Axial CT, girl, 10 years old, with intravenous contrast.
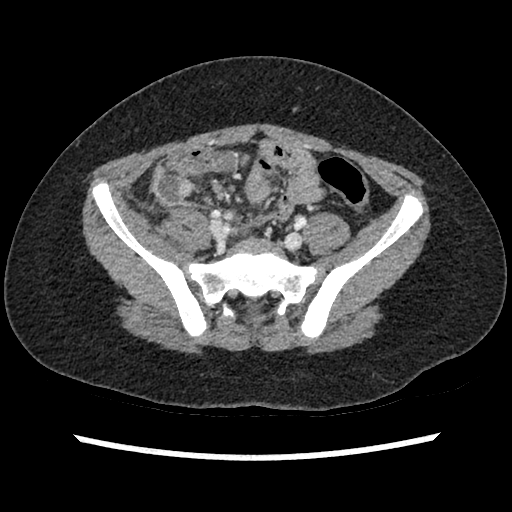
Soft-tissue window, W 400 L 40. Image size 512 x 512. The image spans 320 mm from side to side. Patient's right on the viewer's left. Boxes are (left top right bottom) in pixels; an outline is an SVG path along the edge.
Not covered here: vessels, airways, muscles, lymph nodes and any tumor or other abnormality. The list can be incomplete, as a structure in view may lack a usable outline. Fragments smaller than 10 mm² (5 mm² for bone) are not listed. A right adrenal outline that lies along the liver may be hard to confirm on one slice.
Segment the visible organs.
[{"structure": "small bowel", "location": ["(212 150 250 173)", "outline M263 137L311 153L316 160V175L327 192L319 201L297 205L285 220L275 218L242 234L238 230L242 222L277 209L286 183L287 176L281 171L273 186L255 205L251 206L248 203L244 182Z"]},
{"structure": "large bowel", "location": ["(168 147 215 177)", "(316 155 369 213)"]},
{"structure": "bone", "location": ["outline M100 183L107 184L121 220L136 241L156 257L174 264L182 272L205 321V329L199 335H191L184 326L175 300L162 277L125 243L106 221L92 193V190Z", "outline M238 253L252 255L271 253L299 267H313L316 270L315 278L305 288L302 298L298 302L288 303L282 314L278 313V308L285 298L281 292L273 289L252 296L232 288L227 290L219 301L209 304L203 296L202 287L191 277L190 264H211Z", "(224 307 232 315)", "outline M407 195L413 196L420 203L422 207L421 214L396 240L347 279L332 302L321 332L314 337L307 336L302 331L301 326L309 305L327 275L335 268L356 260L370 250L392 224Z"]},
{"structure": "body surface (skin)", "location": ["outline M234 56L295 58L352 76L404 109L455 159L493 217L509 271L500 312L491 328L471 348L424 371L397 392L377 401L327 411H304L262 407L194 409L152 403L60 375L42 365L24 347L10 324L1 295V278L22 212L44 175L80 134L129 95L188 66Z"]}]